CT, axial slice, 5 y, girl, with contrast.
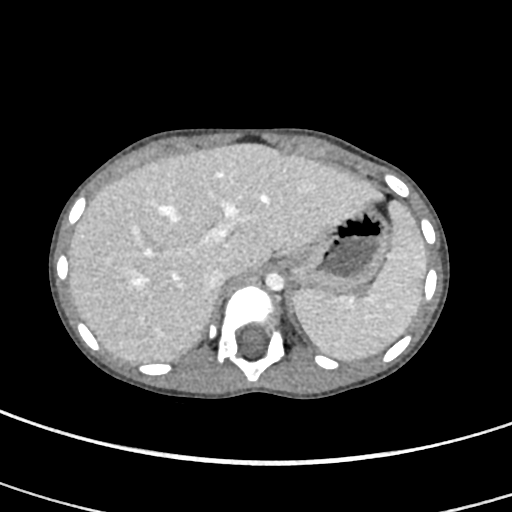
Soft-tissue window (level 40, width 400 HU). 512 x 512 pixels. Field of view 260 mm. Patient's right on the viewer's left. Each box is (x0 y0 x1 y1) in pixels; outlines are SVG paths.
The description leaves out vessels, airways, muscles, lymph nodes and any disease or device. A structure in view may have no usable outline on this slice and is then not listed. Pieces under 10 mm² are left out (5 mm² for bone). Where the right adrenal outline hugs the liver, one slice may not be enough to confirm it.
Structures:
| Organ or tissue | Where |
|---|---|
| Spinal canal | (240 326 265 356) |
| Liver | outline M238 145L264 146L327 164L362 180L385 196L342 215L305 243L273 252L252 269L235 275H229L218 267L211 269L206 277V286L214 291L215 297L206 329L197 345L181 358L146 363L113 355L82 320L74 303L70 248L80 218L98 192L140 166L179 154Z |
| Spleen | outline M392 200L407 208L423 240L425 273L419 307L406 329L379 352L353 361L334 359L319 349L303 328L296 312L295 297L302 290H315L349 302L362 298L392 250L393 226L389 210Z |
| Stomach | outline M362 207H371L377 211L388 228L387 247L376 273L362 285L346 290L317 288L301 282L293 274L288 257Z |
| Bones | (57 256 68 278); (69 198 85 223); (78 324 98 349); (140 364 170 375); outline M248 286L256 287L266 293L270 300L271 310L262 321H249L235 329L234 336L237 347L235 357L249 363L264 358L268 353V347L274 332L280 335L283 349V354L279 359L266 367L253 381L249 380L242 369L228 356L222 361L218 359L222 327L228 302L238 290Z; (315 355 337 369); (384 336 410 361); (385 175 408 196); (421 220 435 243); (425 270 436 299) |
| Skin surface | outline M187 128H300L323 132L390 163L420 188L443 230L449 278L441 312L423 344L407 362L377 381L325 397L303 399L248 393L195 399L163 395L131 385L102 370L80 350L60 318L50 287V245L60 213L78 186L116 153L144 137Z |